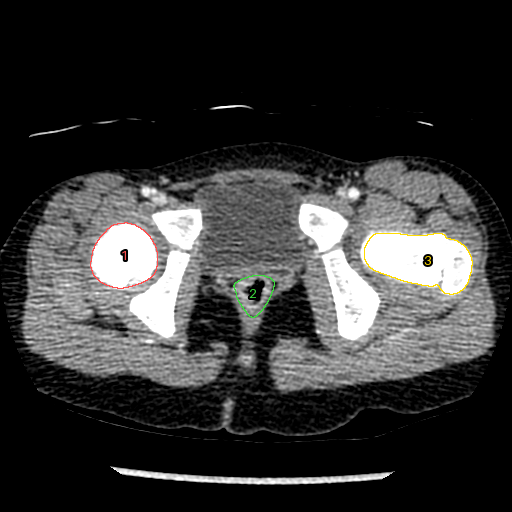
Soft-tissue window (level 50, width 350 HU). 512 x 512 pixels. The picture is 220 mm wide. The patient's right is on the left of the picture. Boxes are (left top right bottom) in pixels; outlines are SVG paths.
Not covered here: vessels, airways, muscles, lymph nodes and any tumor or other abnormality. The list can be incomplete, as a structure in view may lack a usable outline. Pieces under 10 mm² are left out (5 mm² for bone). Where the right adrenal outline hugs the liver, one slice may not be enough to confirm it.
Pediatric CT, axial slice, 4 y, female, with intravenous and oral contrast.
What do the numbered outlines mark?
1: right femoral head
2: rectum
3: left proximal femur
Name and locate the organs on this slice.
Right femoral head: outline M124 222L135 224L150 236L157 251V266L154 274L147 280L132 286L117 288L100 282L92 273L90 261L92 250L99 237L111 225Z. The urinary bladder is at outline M266 182L280 183L292 190L301 248L299 259L292 264L228 271L208 269L203 261L204 216L200 189Z. Rectum: outline M252 275H264L270 277L274 281L273 290L267 303L263 309L254 317L249 316L243 309L236 297L233 286L234 283L238 280Z. The left proximal femur is at outline M375 233H442L447 238L457 240L466 247L472 260L467 284L459 292L449 294L444 293L436 284L428 286L411 283L373 270L364 259V247Z. Other bones at outline M172 250L189 254V258L181 277L173 307V321L175 324L173 334L169 337H164L158 332L153 331L139 319L130 311L129 306L132 298L146 291L163 275L167 264V257Z; outline M183 209H198L201 219V228L189 249L181 248L177 244L169 242L154 223L152 217L153 214L159 212Z; outline M303 204H312L327 208L339 214L346 221L347 225L341 237L329 249L320 251L315 240L304 233L300 227L299 215Z; outline M337 249L341 250L348 265L377 293L380 301L367 331L353 340L347 339L339 333L335 302L322 258L323 255Z. The outer skin contour is at outline M264 141L296 144L349 159L396 155L436 158L461 168L485 188L510 223L511 272L507 299L510 303L488 361L472 389L461 399L430 411L416 414L372 411L333 431L299 437L161 429L77 407L45 393L23 361L1 303L4 299L0 271L1 239L25 209L51 186L85 172L153 166L213 148Z.